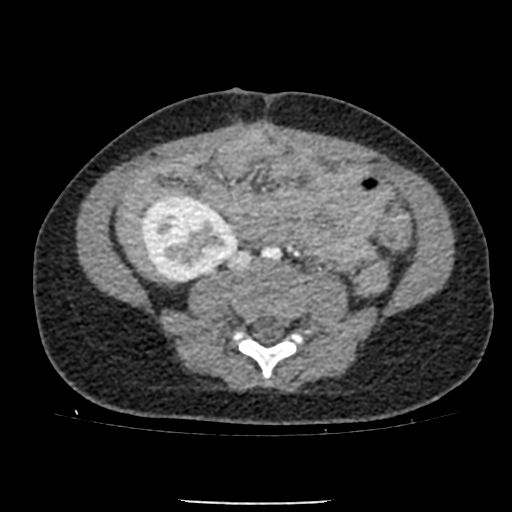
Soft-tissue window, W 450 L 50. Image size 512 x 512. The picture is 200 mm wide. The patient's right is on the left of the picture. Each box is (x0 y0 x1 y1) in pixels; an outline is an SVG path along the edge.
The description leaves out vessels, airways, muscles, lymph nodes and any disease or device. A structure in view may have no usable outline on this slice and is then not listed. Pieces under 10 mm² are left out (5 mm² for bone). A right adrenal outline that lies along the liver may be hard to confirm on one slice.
Pediatric CT, axial slice, girl under 2 years old, with intravenous contrast.
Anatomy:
Small bowel: outline M252 127L266 129L285 145L307 156L366 168L349 180L343 194L353 212L375 221L371 241L380 257L348 277L289 244L248 247L239 242L233 227L211 205L195 196L174 192L146 205L140 218V232L153 268L177 283L161 284L143 279L132 267L114 231L116 207L129 179L151 162L215 146Z; area 32.3 cm²
Large bowel: outline M365 172L377 174L387 181L398 192L407 209L412 225V243L405 253L394 255L386 251L377 241L376 220L354 210L348 201L347 186L355 177Z; (349 260 392 300); area 6.9 cm²
Right kidney: outline M172 195L187 196L206 205L228 225L236 239L235 251L228 259L206 274L186 281L171 279L156 268L146 248L142 230L147 208L157 200Z; area 9.2 cm²
Bone: outline M248 339L268 348L282 342L288 341L294 344L295 349L290 355L280 359L274 365L271 372L267 376L263 373L261 366L255 359L240 350V343Z; outline M254 270H258L261 272L267 279L270 275L274 273L280 275L287 282L291 291L289 301L283 305L275 297L269 296L262 291L251 289L248 285L247 279Z
Body surface (skin): outline M228 89L307 92L363 108L412 139L460 187L485 237L493 318L481 359L454 389L420 409L390 419L338 425L257 427L121 414L84 398L56 371L42 344L33 298L34 252L48 211L77 172L127 128L172 103Z